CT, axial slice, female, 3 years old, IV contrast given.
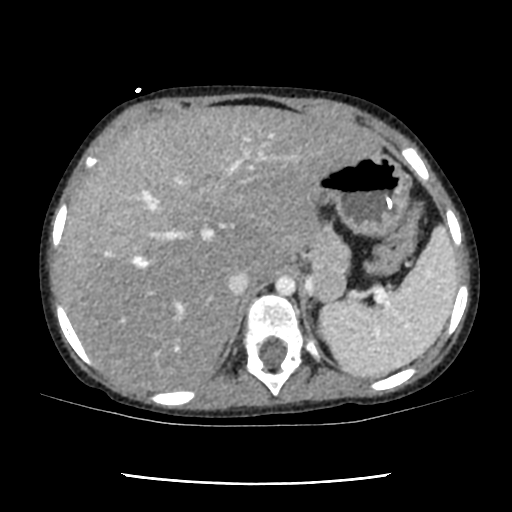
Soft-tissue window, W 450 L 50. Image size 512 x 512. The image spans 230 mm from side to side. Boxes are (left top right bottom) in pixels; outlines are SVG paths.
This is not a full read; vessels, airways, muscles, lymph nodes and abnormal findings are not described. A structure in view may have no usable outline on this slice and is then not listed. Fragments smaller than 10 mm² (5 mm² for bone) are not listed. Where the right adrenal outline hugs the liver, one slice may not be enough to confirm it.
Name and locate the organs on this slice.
[{"structure": "liver", "location": ["outline M234 105L274 108L353 124L371 133L380 147L367 155L345 159L331 166L313 181L310 195L320 221L315 236L304 249L290 253L277 272L264 274L251 284L247 281L246 270L229 276L227 287L239 302L223 350L201 382L185 389L153 390L114 381L94 367L54 293L52 258L62 239L68 206L109 148L126 134L169 116Z"]},
{"structure": "spinal canal", "location": ["(260 339 285 368)"]},
{"structure": "pancreas", "location": ["(311 223 351 302)"]},
{"structure": "stomach", "location": ["outline M376 152H383L399 162L409 185L405 216L393 231L380 237L350 230L334 205L320 206L312 197V186L324 172L347 160Z"]},
{"structure": "spleen", "location": ["outline M438 223L448 232L457 267L455 296L440 333L423 353L392 372L377 376L348 372L339 364L324 339L319 325L320 311L331 304L351 301H359L372 309L383 308L415 266Z"]},
{"structure": "large intestine", "location": ["outline M414 198L426 203L425 211L418 226V248L402 262L400 270L391 275L371 277L365 274L361 266V261L370 256L372 248L376 243L393 234L402 225L410 209L411 201Z"]},
{"structure": "bones", "location": ["(53 205 66 245)", "outline M58 307H61L65 312L84 349L90 362L89 363L84 361L77 354L66 339L59 323L57 314Z", "(153 391 193 405)", "outline M268 295L284 298L291 305L302 339L299 350L300 362L275 395L247 367L246 338L249 331V310L256 300Z with a hole M272 335L284 337L288 341L289 349L286 358L282 361V368L272 374H266L260 369L259 359L261 356L256 350V345L263 337Z", "(306 342 317 355)", "(372 369 414 390)", "(402 148 428 179)", "(446 210 461 244)", "(449 286 467 333)"]},
{"structure": "skin surface", "location": ["outline M208 85L309 88L355 96L400 120L432 155L457 194L471 225L478 256L479 293L465 342L448 367L428 385L406 397L382 404L348 405L301 414L244 419H196L151 413L118 403L82 381L65 362L46 322L40 291L39 258L46 213L66 168L91 130L122 103L155 90Z"]}]